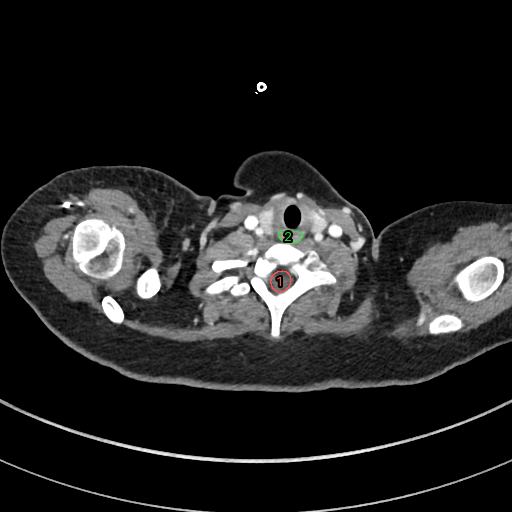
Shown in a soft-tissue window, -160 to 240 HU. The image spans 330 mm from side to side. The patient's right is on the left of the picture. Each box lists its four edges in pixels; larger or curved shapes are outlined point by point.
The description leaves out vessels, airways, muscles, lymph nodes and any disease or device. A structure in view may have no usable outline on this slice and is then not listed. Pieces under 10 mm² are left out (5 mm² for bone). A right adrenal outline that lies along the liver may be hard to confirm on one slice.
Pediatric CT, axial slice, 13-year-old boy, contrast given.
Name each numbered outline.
1: spinal canal
2: esophagus
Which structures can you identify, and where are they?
[{"structure": "spinal canal", "location": ["left=270, top=270, right=290, bottom=292"]},
{"structure": "esophagus", "location": ["left=278, top=230, right=302, bottom=243"]},
{"structure": "bones", "location": ["outline (94, 219) (102, 221) (110, 229) (115, 228) (123, 237) (122, 270) (119, 276) (112, 280) (90, 277) (80, 268) (80, 263) (73, 254) (73, 237) (76, 227) (83, 221)", "left=102, top=296, right=123, bottom=322", "left=137, top=269, right=160, bottom=297", "outline (226, 277) (236, 277) (236, 282) (239, 285) (244, 283) (247, 284) (249, 287) (248, 291) (246, 293) (240, 293) (235, 295) (231, 291) (234, 286) (233, 285) (216, 293) (210, 293) (207, 291) (207, 289) (213, 283)", "left=212, top=260, right=246, bottom=272", "outline (275, 244) (288, 244) (299, 250) (303, 255) (296, 261) (289, 261) (287, 263) (280, 263) (274, 257) (266, 259) (270, 263) (274, 263) (275, 266) (260, 279) (272, 295) (277, 296) (284, 293) (297, 281) (298, 275) (293, 270) (293, 266) (296, 264) (302, 265) (308, 257) (315, 259) (305, 266) (307, 270) (313, 272) (318, 268) (321, 271) (328, 272) (335, 279) (333, 282) (321, 283) (311, 287) (295, 298) (281, 314) (279, 332) (276, 336) (272, 334) (272, 315) (268, 305) (251, 283) (252, 278) (259, 276) (254, 271) (257, 260) (259, 258) (266, 259) (265, 253)", "left=430, top=315, right=461, bottom=332", "left=456, top=257, right=503, bottom=300"]},
{"structure": "skin surface", "location": ["outline (272, 150) (294, 154) (310, 164) (376, 228) (442, 202) (510, 203) (510, 343) (495, 347) (432, 379) (411, 385) (273, 392) (226, 391) (144, 382) (96, 363) (65, 344) (39, 318) (1, 267) (1, 227) (30, 194) (64, 172) (92, 166) (141, 166) (163, 172) (196, 192) (218, 196) (232, 189) (236, 174) (246, 160)"]}]